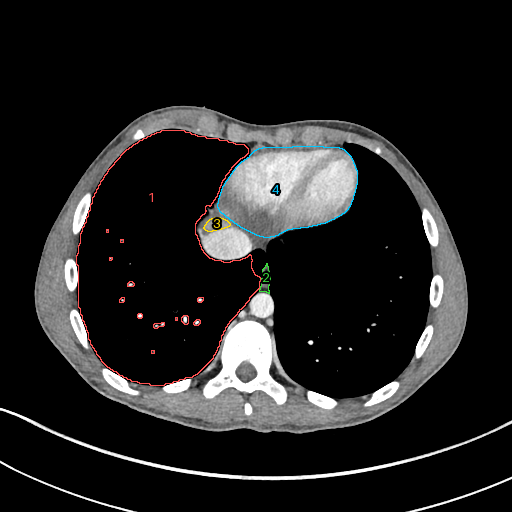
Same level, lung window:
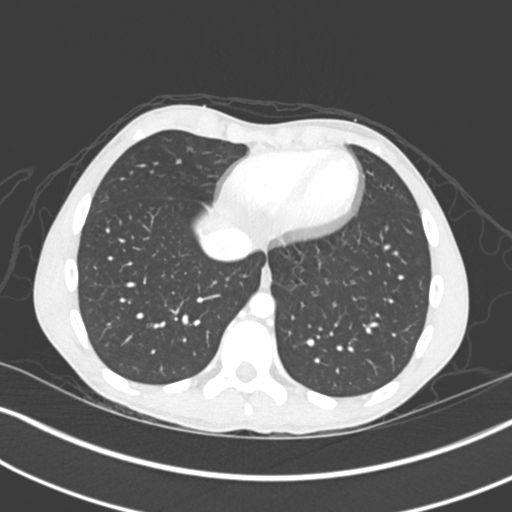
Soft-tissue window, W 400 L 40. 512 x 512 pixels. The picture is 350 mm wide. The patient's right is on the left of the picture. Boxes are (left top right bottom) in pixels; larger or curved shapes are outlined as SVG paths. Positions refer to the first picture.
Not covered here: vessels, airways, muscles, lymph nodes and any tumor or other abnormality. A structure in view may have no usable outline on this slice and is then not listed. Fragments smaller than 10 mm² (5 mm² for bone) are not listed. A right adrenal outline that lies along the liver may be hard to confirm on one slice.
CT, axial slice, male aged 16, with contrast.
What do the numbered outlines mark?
1: right lung
2: esophagus
3: liver
4: heart
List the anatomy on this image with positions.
Spinal canal: (236 362 255 381)
Right lung: outline M161 130H184L198 136L244 144L248 148V153L225 176L211 205L205 207V213L195 224V233L203 251L215 260L229 262L250 254L251 267L261 279L259 288L225 328L213 358L197 374L164 385H150L131 381L107 367L90 344L78 307L76 255L92 197L108 169L126 149Z
Left lung: outline M348 144L366 148L383 159L413 195L429 245L431 280L425 324L402 371L369 393L331 397L295 381L283 367L274 334V299L270 293L272 277L266 264L261 268L258 266V252L265 251L274 240L282 241L287 234L306 236L321 232L350 211L358 188L359 172L346 148Z
Heart: outline M292 146L339 147L351 156L357 170V184L351 204L344 213L325 223L263 237L240 227L219 211L217 203L222 186L241 161L258 148Z
Esophagus: (259 263 270 293)
Liver: (203 217 230 231)
Skeleton: (64 260 77 290); outline M73 310H75L78 313L83 324L86 335V347L78 339L72 327L70 321V313Z; outline M87 194L89 195V206L81 227L75 233L72 228L73 216L78 204Z; outline M104 369L109 370L124 379L127 382V385L132 390H135L137 393H127L112 386L106 381L103 375Z; (134 130 143 138); (164 379 190 393); outline M247 320L263 326L270 337L272 355L268 373L285 391L286 399L281 404L260 389L248 392L227 387L211 398H207L203 393L208 382L223 367L221 355L224 340L229 331L235 325Z with a hole M245 359L249 360L257 370V375L247 383L240 381L235 375L236 367Z; (244 403 252 414); outline M310 391L331 398L336 403L335 405L329 409L322 408L316 405L308 399V392Z; outline M392 382H396L398 384V387L388 398L371 405L365 404L371 399L376 391Z; outline M428 326L432 327V336L423 353L419 357H417L416 346L424 330Z; (422 210 438 245); (430 275 443 306)
Outer skin contour: outline M171 106L208 108L252 124L302 120L351 122L383 137L409 162L447 223L467 287V315L457 347L410 396L369 421L340 429L309 433L253 429L208 431L152 417L105 397L87 383L57 349L40 323L34 300L36 274L48 234L73 189L99 154L134 120Z